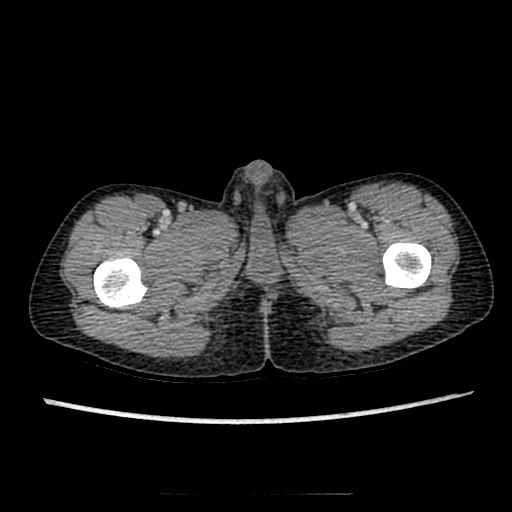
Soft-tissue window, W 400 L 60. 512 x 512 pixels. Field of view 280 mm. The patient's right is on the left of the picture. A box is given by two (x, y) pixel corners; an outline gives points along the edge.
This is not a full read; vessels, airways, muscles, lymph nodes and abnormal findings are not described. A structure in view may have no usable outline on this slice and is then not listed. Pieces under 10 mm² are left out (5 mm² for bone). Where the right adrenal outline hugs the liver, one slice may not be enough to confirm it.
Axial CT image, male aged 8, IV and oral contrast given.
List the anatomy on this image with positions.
Right proximal femur: (94, 259)-(146, 305). Left proximal femur: (383, 243)-(430, 288). Skin surface: outline (251, 162) (269, 164) (296, 190) (305, 194) (394, 172) (416, 174) (436, 183) (460, 206) (483, 246) (493, 277) (493, 300) (488, 313) (461, 334) (405, 359) (368, 369) (318, 374) (265, 368) (242, 375) (211, 378) (151, 375) (68, 349) (37, 332) (29, 313) (32, 281) (52, 236) (82, 197) (111, 184) (141, 184) (213, 198) (221, 193) (238, 169).